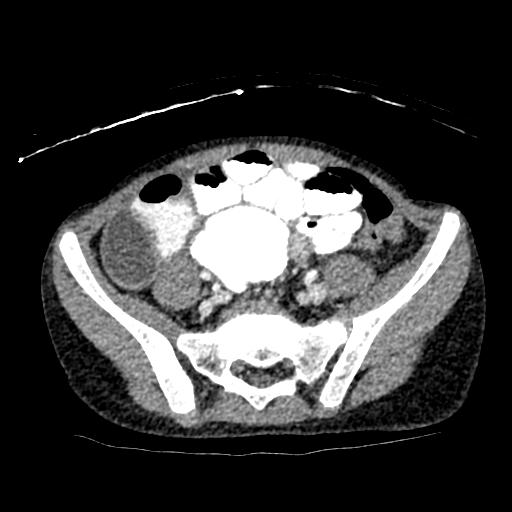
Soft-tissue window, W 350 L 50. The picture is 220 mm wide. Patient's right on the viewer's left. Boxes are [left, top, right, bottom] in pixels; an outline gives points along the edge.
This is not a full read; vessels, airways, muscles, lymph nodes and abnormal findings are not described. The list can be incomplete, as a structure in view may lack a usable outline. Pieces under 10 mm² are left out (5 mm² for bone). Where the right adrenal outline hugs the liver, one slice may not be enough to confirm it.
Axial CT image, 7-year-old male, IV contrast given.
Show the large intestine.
Outline 124,209 149,234 157,262 157,272 154,278 144,287 135,290 125,289 110,278 104,269 100,251 101,236 106,225 115,214; outline 325,166 342,166 354,170 367,177 381,189 399,209 405,225 405,237 401,241 388,240 380,253 371,253 353,247 352,241 364,224 362,196 343,177 326,171; about 11.8 cm² on this slice.
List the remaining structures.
- Small intestine: outline 250,149 263,150 276,158 316,164 322,171 343,179 359,195 362,223 344,250 319,253 307,263 292,262 280,276 242,293 226,289 209,269 198,265 187,250 166,261 160,260 150,232 126,206 145,183 157,176; about 40.6 cm² on this slice
- Skeleton: outline 67,232 75,235 94,279 112,302 129,316 159,332 169,342 192,385 194,403 192,409 179,413 170,407 141,344 76,280 59,247 63,235; outline 446,213 458,217 459,227 443,259 427,281 380,328 337,405 325,406 320,396 344,350 344,342 334,350 319,375 309,382 297,378 291,395 273,397 260,409 242,395 226,391 221,384 198,371 177,345 183,334 211,333 246,313 281,315 303,328 335,320 343,325 348,337 355,317 384,304 413,277 436,239 with a hole 285,356 296,366 296,376 268,388 250,386 229,371 230,364 238,358 265,366
- Outer skin contour: outline 263,135 301,136 335,146 380,169 415,196 454,208 467,222 484,280 483,344 467,395 444,420 422,429 397,433 177,440 143,435 112,425 85,407 70,388 48,333 40,287 44,256 60,224 76,209 101,196 129,174 173,150 211,138